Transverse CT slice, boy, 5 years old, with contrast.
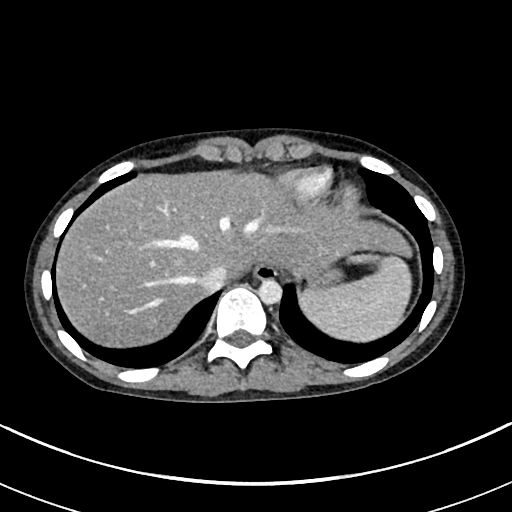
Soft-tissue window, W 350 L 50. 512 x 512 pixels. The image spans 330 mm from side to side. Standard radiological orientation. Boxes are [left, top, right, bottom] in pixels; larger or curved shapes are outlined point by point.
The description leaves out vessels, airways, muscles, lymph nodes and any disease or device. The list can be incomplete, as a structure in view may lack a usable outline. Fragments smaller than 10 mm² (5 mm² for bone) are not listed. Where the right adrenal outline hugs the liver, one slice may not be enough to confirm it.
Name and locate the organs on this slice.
Vertebral canal: [231, 330, 250, 346]
Right lung: outline 215,294 217,295 215,305 195,340 177,356 150,367 116,365 93,355 66,330 57,309 58,304 74,329 91,343 102,348 124,350 150,346 169,337 197,304; outline 128,174 131,175 129,179 112,187 94,199 87,206 81,208 90,196 101,185 119,176
Left lung: outline 363,170 382,174 396,182 425,218 431,240 433,282 431,295 419,320 397,344 364,361 336,361 302,346 284,328 280,321 280,305 287,286 295,293 300,313 317,331 332,340 359,346 381,340 395,332 413,312 424,285 418,241 404,224 371,203 361,173
Heart: outline 301,164 328,164 352,172 363,187 361,205 350,213 325,217 309,215 291,206 281,195 277,179 284,169
Esophagus: [253, 264, 277, 279]
Liver: outline 244,173 273,179 281,198 303,216 361,218 385,224 401,235 411,255 359,249 340,256 308,277 288,266 257,261 236,278 226,281 226,270 216,265 197,280 210,293 196,301 172,330 143,344 105,345 89,338 73,324 58,293 57,261 67,232 87,208 119,186 141,178
Spleen: outline 362,254 401,259 409,268 411,288 403,314 390,330 373,339 352,341 331,335 316,325 302,309 300,296 307,288 329,288 373,274 378,269 375,264 346,261 348,256
Stomach: [309, 267, 343, 287]
Bone: [41, 271, 51, 299]; outline 68,209 72,210 71,217 62,232 58,236 56,236 54,235 55,223 60,215; outline 59,330 68,334 75,341 79,346 84,359 81,359 76,356 62,343 58,336; outline 124,162 129,162 132,164 131,168 128,171 102,182 99,180 104,172; [119, 368, 157, 382]; outline 219,339 231,346 238,348 247,347 258,340 261,340 271,347 271,351 270,353 259,353 254,356 244,367 240,367 231,358 225,356 217,356 209,360 208,354 216,343 216,341; [217, 288, 265, 337]; outline 382,357 388,359 386,364 372,374 366,376 351,376 344,373 348,369 354,368; outline 364,157 374,158 383,162 392,169 392,172 382,173 368,168 362,163 361,160; outline 416,196 424,198 431,204 435,213 435,217 432,220 428,219 419,208 415,201; outline 432,301 436,303 435,310 429,321 421,330 419,327 422,316 425,309; [433, 247, 443, 273]
Body surface (skin): outline 245,128 299,128 351,136 380,148 416,172 445,206 461,244 463,291 448,331 426,357 409,369 379,383 331,395 190,403 124,395 85,383 44,347 28,314 24,276 28,252 38,228 56,203 83,176 123,150 169,136